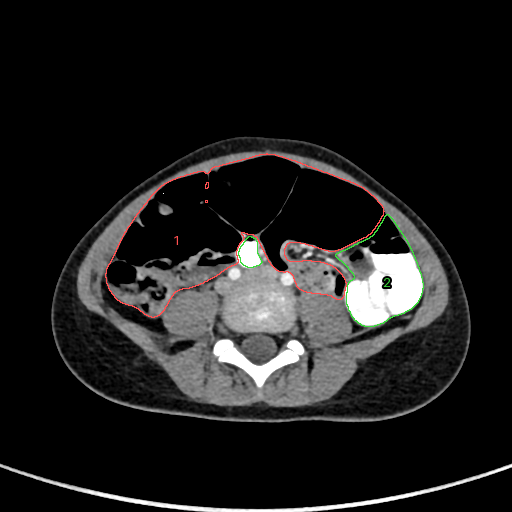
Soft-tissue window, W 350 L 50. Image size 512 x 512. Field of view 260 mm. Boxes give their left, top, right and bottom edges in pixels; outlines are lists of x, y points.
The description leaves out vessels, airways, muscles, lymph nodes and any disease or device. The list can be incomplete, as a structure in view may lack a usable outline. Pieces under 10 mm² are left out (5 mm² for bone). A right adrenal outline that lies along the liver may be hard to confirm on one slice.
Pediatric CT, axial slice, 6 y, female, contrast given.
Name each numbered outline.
1: large intestine
2: small intestine
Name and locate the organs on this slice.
Small intestine: outline (248, 236) (251, 236) (256, 239) (257, 252) (262, 261) (259, 265) (253, 267) (247, 267) (243, 265) (240, 262) (240, 258) (238, 255) (240, 246); outline (386, 214) (407, 240) (421, 273) (423, 288) (418, 302) (411, 309) (383, 323) (364, 326) (354, 320) (346, 304) (347, 284) (354, 276) (335, 254) (371, 236); 17.4 cm². Large intestine: outline (266, 153) (295, 160) (353, 182) (382, 205) (383, 215) (372, 232) (341, 249) (328, 251) (299, 242) (290, 242) (284, 249) (290, 261) (320, 261) (335, 267) (346, 282) (341, 299) (299, 289) (289, 272) (278, 271) (270, 264) (257, 238) (243, 232) (243, 240) (236, 251) (236, 264) (203, 283) (176, 291) (159, 315) (148, 316) (114, 297) (106, 283) (106, 268) (127, 227) (161, 185) (186, 174) (207, 173) (214, 166); 67.6 cm². Bones: outline (221, 340) (230, 341) (248, 361) (260, 366) (269, 362) (283, 352) (288, 347) (289, 342) (293, 340) (298, 342) (303, 350) (295, 361) (277, 368) (261, 384) (258, 384) (245, 370) (239, 366) (220, 360) (214, 352) (214, 347). Skin surface at outline (234, 137) (292, 139) (327, 148) (352, 162) (406, 204) (439, 239) (463, 285) (470, 329) (463, 363) (452, 382) (436, 398) (407, 414) (370, 422) (221, 421) (144, 411) (115, 403) (89, 389) (69, 370) (54, 340) (51, 314) (58, 278) (77, 243) (114, 204) (139, 184) (198, 148).